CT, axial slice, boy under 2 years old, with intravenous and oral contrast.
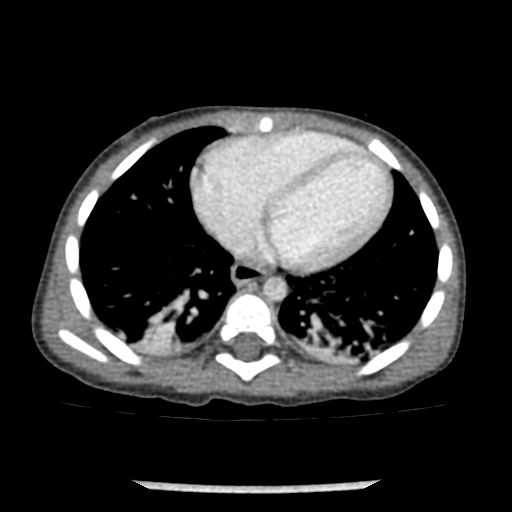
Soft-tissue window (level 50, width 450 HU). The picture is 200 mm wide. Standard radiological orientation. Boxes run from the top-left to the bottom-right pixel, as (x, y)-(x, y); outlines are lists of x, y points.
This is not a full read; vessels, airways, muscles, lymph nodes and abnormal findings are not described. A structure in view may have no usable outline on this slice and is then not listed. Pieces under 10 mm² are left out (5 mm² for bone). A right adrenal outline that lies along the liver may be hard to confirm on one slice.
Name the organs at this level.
Right lung, heart, esophagus, spinal canal and left lung.
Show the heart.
Outline (298, 129) (337, 136) (363, 148) (386, 168) (392, 188) (388, 208) (367, 240) (338, 261) (310, 271) (262, 265) (228, 249) (203, 225) (191, 191) (196, 163) (215, 146) (242, 135).
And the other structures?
- Right lung: outline (204, 125) (217, 126) (225, 134) (206, 147) (191, 172) (193, 207) (206, 231) (241, 268) (241, 276) (235, 280) (235, 292) (220, 319) (203, 335) (191, 340) (183, 339) (172, 323) (157, 317) (137, 337) (130, 338) (106, 326) (94, 313) (80, 273) (80, 235) (99, 197) (141, 156) (173, 134)
- Esophagus: (232, 263)-(266, 285)
- Spinal canal: (234, 335)-(260, 360)
- Left lung: outline (400, 185) (407, 185) (419, 202) (433, 234) (437, 264) (431, 292) (419, 316) (408, 330) (396, 334) (384, 321) (380, 309) (369, 309) (344, 286) (343, 275) (348, 261) (382, 227) (392, 207) (395, 189)
- Bones: outline (60, 330) (66, 330) (73, 334) (100, 352) (105, 356) (106, 360) (100, 361) (73, 347) (62, 339) (59, 335); (65, 236)-(78, 272); (70, 279)-(89, 317); (78, 190)-(97, 225); outline (97, 328) (101, 328) (107, 331) (123, 342) (139, 358) (139, 363) (134, 364) (124, 361) (109, 350) (97, 337) (95, 333) (95, 330); outline (151, 140) (153, 140) (151, 144) (127, 169) (117, 177) (112, 177) (112, 174) (116, 168) (132, 152); outline (219, 354) (228, 354) (235, 360) (239, 360) (245, 363) (259, 361) (267, 355) (275, 356) (279, 361) (259, 371) (251, 378) (246, 380) (236, 372) (219, 362) (216, 359) (216, 357); (221, 294)-(274, 343); (261, 119)-(270, 129); (359, 342)-(408, 373); (368, 139)-(400, 169); (420, 192)-(439, 227); (422, 291)-(444, 326); (438, 245)-(452, 281)
- Skin surface: outline (228, 105) (308, 107) (346, 114) (391, 133) (421, 160) (449, 204) (465, 260) (466, 294) (461, 335) (453, 356) (441, 370) (399, 395) (375, 401) (333, 401) (298, 407) (230, 403) (186, 406) (97, 389) (63, 372) (44, 356) (33, 333) (33, 303) (54, 227) (78, 179) (110, 144) (147, 120) (185, 110)